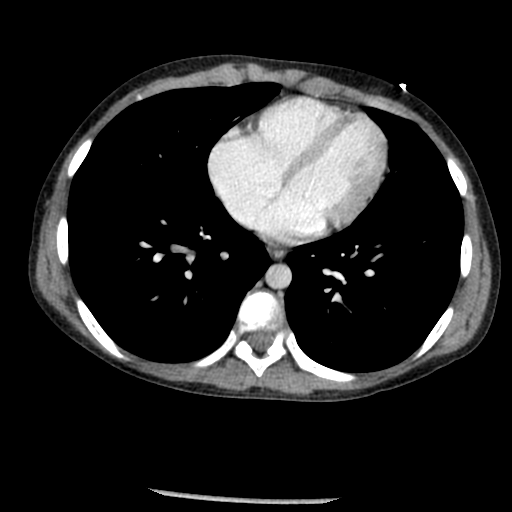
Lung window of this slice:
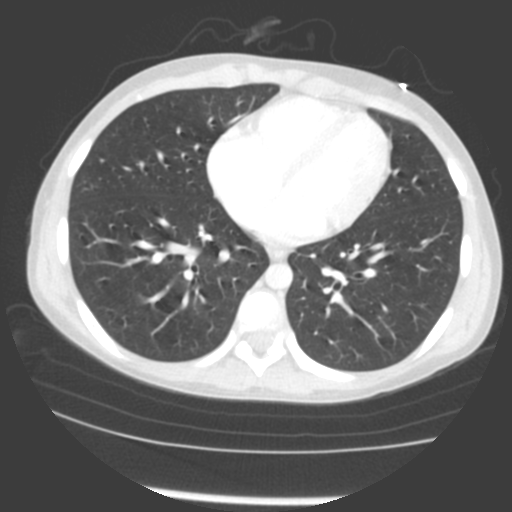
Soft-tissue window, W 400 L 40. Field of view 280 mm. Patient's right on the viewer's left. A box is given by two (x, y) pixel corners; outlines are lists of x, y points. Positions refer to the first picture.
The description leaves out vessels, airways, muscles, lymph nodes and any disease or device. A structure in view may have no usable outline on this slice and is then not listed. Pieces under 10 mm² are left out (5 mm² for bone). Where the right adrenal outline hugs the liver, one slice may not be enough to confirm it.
Pediatric CT, axial slice, girl, 8 years old, with intravenous and oral contrast.
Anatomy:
Right lung: outline (264, 82) (277, 84) (278, 92) (258, 109) (231, 120) (232, 125) (209, 150) (205, 168) (213, 195) (231, 219) (265, 249) (269, 258) (267, 268) (241, 299) (226, 337) (205, 355) (189, 361) (155, 361) (125, 349) (99, 323) (72, 277) (68, 201) (75, 174) (100, 132) (137, 102) (170, 90) (231, 88) with a hole (201, 225) (212, 237) (210, 240) (203, 241) (198, 235) with a hole (141, 239) (153, 247) (148, 250) (141, 248) (137, 244) with a hole (170, 242) (189, 245) (198, 251) (191, 266) (182, 254) (168, 253) (157, 264) (151, 261) (152, 255) (156, 251) (165, 252) with a hole (223, 249) (230, 254) (223, 262) (219, 258) with a hole (188, 268) (194, 274) (190, 280) (183, 276)
Heart: outline (292, 94) (358, 108) (375, 123) (386, 140) (383, 177) (358, 215) (337, 231) (294, 246) (255, 235) (238, 223) (221, 202) (208, 172) (210, 154) (224, 134) (271, 102)
Spinal canal: (249, 332)-(272, 351)
Esophagus: (267, 246)-(288, 260)
Left lung: outline (369, 108) (412, 122) (433, 143) (457, 189) (463, 213) (463, 232) (455, 287) (425, 338) (406, 357) (392, 365) (371, 371) (344, 371) (319, 363) (298, 344) (286, 313) (286, 293) (293, 276) (287, 259) (299, 246) (324, 240) (348, 228) (373, 200) (392, 171) (392, 144) (368, 114) with a hole (356, 243) (360, 245) (359, 253) (350, 260) (347, 256) with a hole (382, 250) (385, 255) (370, 264) (370, 257) with a hole (323, 267) (341, 271) (348, 282) (343, 286) (325, 276) (321, 272) with a hole (368, 267) (376, 271) (371, 278) (362, 273) with a hole (335, 290) (342, 294) (351, 314) (339, 304) (329, 301)
Skeleton: (57, 219)-(67, 262); (68, 141)-(90, 175); outline (79, 302) (81, 302) (88, 309) (96, 322) (111, 340) (116, 350) (122, 356) (121, 357) (115, 355) (103, 346) (88, 329) (80, 315) (78, 308); outline (232, 332) (235, 335) (235, 340) (225, 353) (211, 363) (206, 365) (200, 365) (200, 362) (217, 351) (226, 343); outline (280, 334) (283, 335) (281, 345) (285, 351) (278, 359) (269, 364) (260, 376) (258, 376) (249, 364) (239, 357) (236, 353) (236, 346) (243, 341) (250, 347) (251, 354) (255, 358) (263, 359) (269, 355) (267, 350); (239, 292)-(275, 329); outline (291, 333) (297, 346) (307, 357) (326, 368) (346, 374) (350, 378) (345, 381) (331, 380) (320, 377) (310, 371) (303, 369) (296, 361) (288, 346) (287, 339); outline (448, 309) (452, 311) (452, 316) (445, 329) (433, 344) (419, 355) (418, 354) (422, 349) (429, 334); (448, 160)-(466, 194); (461, 236)-(472, 275)
Outer skin contour: outline (216, 54) (313, 62) (361, 71) (407, 90) (444, 121) (477, 172) (499, 245) (497, 302) (489, 328) (473, 350) (415, 381) (356, 399) (323, 402) (242, 399) (189, 393) (130, 375) (80, 346) (49, 319) (32, 293) (28, 256) (38, 195) (56, 158) (86, 117) (132, 77) (167, 62)